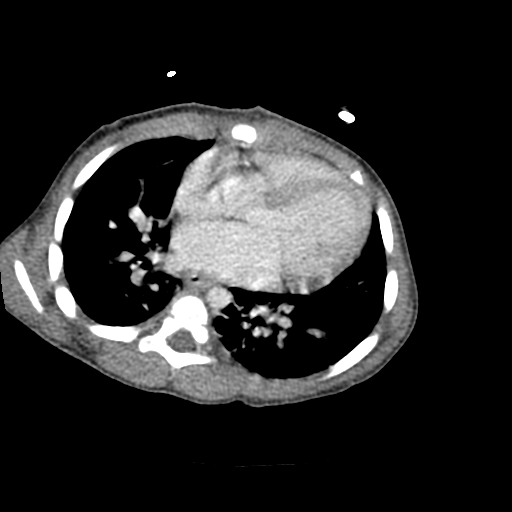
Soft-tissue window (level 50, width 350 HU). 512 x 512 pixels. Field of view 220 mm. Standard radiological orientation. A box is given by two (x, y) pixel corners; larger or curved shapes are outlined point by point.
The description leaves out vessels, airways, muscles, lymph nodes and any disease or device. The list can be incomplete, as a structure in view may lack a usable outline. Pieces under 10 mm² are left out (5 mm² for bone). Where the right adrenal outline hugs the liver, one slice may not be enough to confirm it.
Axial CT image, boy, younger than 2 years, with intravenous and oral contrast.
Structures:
The spinal canal is at (170, 330)-(193, 352). Right lung at outline (174, 136) (210, 140) (211, 144) (184, 167) (169, 211) (159, 221) (162, 228) (167, 228) (167, 243) (148, 246) (139, 256) (123, 250) (117, 259) (127, 265) (129, 280) (134, 286) (147, 286) (156, 291) (158, 285) (150, 281) (150, 276) (162, 272) (176, 281) (175, 287) (167, 303) (143, 321) (130, 325) (100, 323) (83, 311) (66, 278) (62, 246) (66, 223) (82, 188) (108, 159) (138, 142) with a hole (134, 205) (153, 218) (151, 239) (147, 244) (141, 241) (127, 214). The left lung is at outline (375, 218) (385, 256) (385, 280) (381, 311) (368, 334) (335, 362) (307, 375) (268, 377) (242, 364) (235, 357) (235, 351) (224, 344) (216, 329) (216, 319) (226, 316) (224, 310) (229, 305) (236, 307) (242, 318) (241, 327) (256, 339) (267, 338) (276, 327) (280, 345) (295, 325) (291, 317) (294, 306) (285, 301) (274, 307) (256, 303) (243, 311) (232, 290) (309, 295) (323, 288) (360, 255). Heart: outline (221, 144) (311, 156) (326, 162) (359, 186) (369, 198) (370, 218) (365, 240) (353, 261) (323, 286) (308, 293) (256, 290) (226, 284) (182, 263) (171, 247) (171, 220) (176, 195) (188, 167) (199, 156). Esophagus: (183, 272)-(206, 287). Bones: outline (16, 261) (20, 262) (25, 270) (29, 282) (41, 306) (40, 311) (33, 305) (18, 280) (15, 270); (48, 244)-(62, 280); (54, 198)-(72, 240); (56, 287)-(75, 317); outline (111, 147) (113, 149) (91, 175) (81, 184) (74, 186) (76, 178) (82, 169) (98, 154) (107, 148); (90, 325)-(137, 341); outline (186, 296) (193, 296) (199, 299) (205, 308) (207, 318) (206, 322) (202, 325) (207, 331) (207, 339) (202, 343) (198, 342) (188, 329) (180, 327) (168, 335) (165, 338) (165, 342) (176, 352) (198, 354) (210, 360) (205, 363) (188, 364) (177, 368) (171, 365) (157, 351) (141, 351) (139, 344) (143, 338) (157, 333) (166, 318) (174, 317) (171, 312) (173, 305); (234, 125)-(255, 141); outline (374, 335) (377, 336) (376, 342) (373, 347) (363, 357) (343, 371) (333, 375) (329, 374) (332, 371) (333, 367) (340, 360) (362, 341); (378, 207)-(393, 252); (384, 270)-(397, 309). Skin surface at outline (186, 103) (226, 109) (263, 108) (346, 147) (378, 176) (393, 201) (403, 229) (417, 291) (417, 313) (402, 345) (371, 376) (341, 391) (293, 403) (255, 406) (241, 399) (207, 403) (137, 387) (110, 377) (53, 345) (7, 309) (0, 270) (1, 242) (36, 209) (75, 150) (99, 128) (121, 118).